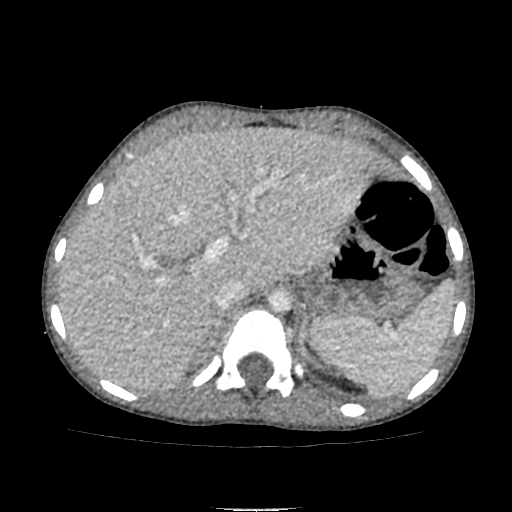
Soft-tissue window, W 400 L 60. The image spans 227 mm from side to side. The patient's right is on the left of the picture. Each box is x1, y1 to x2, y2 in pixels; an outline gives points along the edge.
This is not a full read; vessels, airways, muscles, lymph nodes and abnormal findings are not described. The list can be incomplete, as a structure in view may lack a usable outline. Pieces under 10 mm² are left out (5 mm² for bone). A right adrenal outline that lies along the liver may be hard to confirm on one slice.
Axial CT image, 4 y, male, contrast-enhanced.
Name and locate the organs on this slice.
Vertebral canal at x1=238 y1=353 x2=273 y2=383. The liver is at outline [235, 128, 294, 129, 341, 138, 382, 156, 406, 176, 388, 174, 369, 179, 358, 192, 331, 246, 319, 260, 288, 270, 258, 291, 250, 291, 239, 280, 225, 282, 214, 297, 213, 319, 176, 386, 141, 390, 101, 376, 77, 352, 60, 310, 62, 264, 73, 235, 111, 183, 149, 150, 181, 136]; area 100.2 cm². The spleen is at outline [446, 278, 451, 279, 455, 286, 447, 331, 431, 363, 405, 388, 386, 396, 372, 396, 362, 384, 340, 373, 316, 350, 310, 335, 314, 319, 350, 314, 366, 318, 384, 331, 394, 333, 400, 322]; area 17.6 cm². The stomach is at outline [348, 223, 356, 225, 395, 269, 424, 290, 421, 299, 409, 310, 394, 317, 375, 317, 327, 311, 318, 307, 315, 295, 318, 279, 340, 232]; area 12.4 cm². Large bowel: outline [382, 177, 414, 182, 433, 201, 446, 233, 451, 262, 449, 271, 444, 275, 427, 278, 401, 270, 353, 217, 352, 208, 361, 191, 372, 180]; area 13.4 cm². Right adrenal: x1=191 y1=330 x2=218 y2=368. Left adrenal at x1=298 y1=317 x2=313 y2=363. Left kidney at x1=315 y1=360 x2=324 y2=371. The bone is at x1=53 y1=305 x2=65 y2=338; x1=55 y1=239 x2=66 y2=261; x1=88 y1=183 x2=103 y2=204; x1=100 y1=380 x2=136 y2=400; x1=193 y1=356 x2=221 y2=386; outline [253, 310, 266, 311, 281, 323, 286, 341, 285, 347, 291, 358, 289, 375, 293, 383, 286, 396, 283, 396, 278, 389, 269, 388, 266, 385, 274, 372, 273, 362, 266, 355, 255, 350, 243, 355, 236, 364, 239, 375, 244, 381, 241, 387, 227, 389, 217, 387, 217, 380, 224, 370, 223, 351, 233, 328, 244, 314]; x1=296 y1=365 x2=302 y2=374; x1=340 y1=403 x2=364 y2=416; x1=401 y1=155 x2=431 y2=190; x1=408 y1=369 x2=438 y2=398; x1=447 y1=229 x2=462 y2=260; x1=453 y1=302 x2=463 y2=334. Body surface (skin) at outline [192, 101, 260, 108, 350, 108, 393, 130, 424, 159, 459, 222, 469, 249, 474, 281, 473, 322, 465, 350, 450, 378, 428, 401, 397, 419, 354, 431, 294, 431, 239, 424, 182, 425, 112, 406, 86, 390, 66, 369, 49, 339, 42, 312, 42, 273, 52, 236, 94, 171, 134, 128, 165, 108].